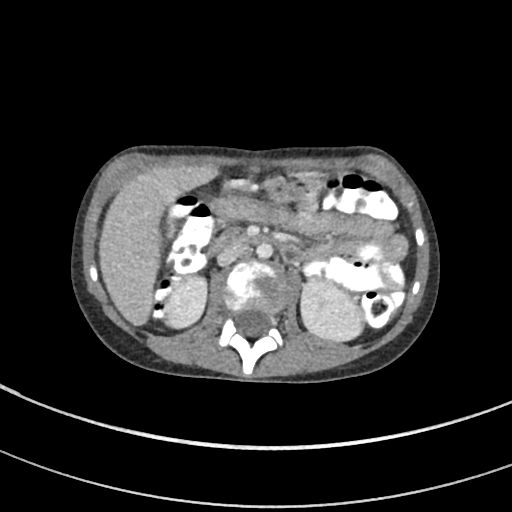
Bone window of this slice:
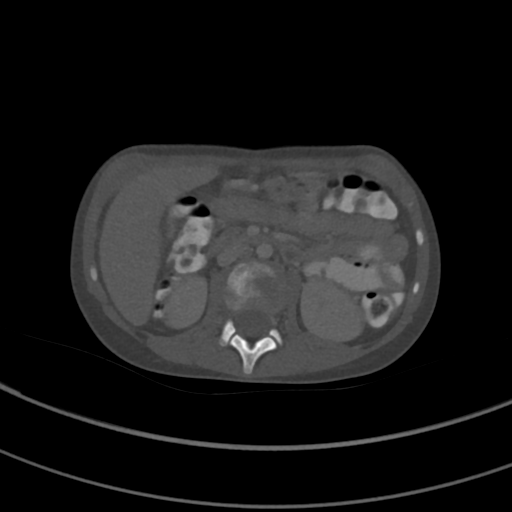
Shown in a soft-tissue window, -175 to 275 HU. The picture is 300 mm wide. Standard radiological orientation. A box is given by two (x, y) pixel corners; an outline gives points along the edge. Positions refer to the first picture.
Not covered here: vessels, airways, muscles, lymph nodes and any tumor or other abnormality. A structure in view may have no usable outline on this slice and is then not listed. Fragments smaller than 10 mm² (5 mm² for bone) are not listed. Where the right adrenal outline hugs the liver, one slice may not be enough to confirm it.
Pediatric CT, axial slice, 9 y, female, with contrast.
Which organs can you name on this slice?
Liver, stomach, duodenum, small bowel, large bowel, right kidney and left kidney.
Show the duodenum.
Outline (233, 226) (242, 227) (248, 236) (264, 234) (271, 236) (280, 242) (299, 246) (303, 251) (302, 259) (296, 265) (286, 264) (282, 261) (279, 253) (274, 246) (267, 241) (261, 241) (254, 244) (241, 242) (228, 243) (216, 255) (209, 257) (208, 251) (212, 242) (223, 231).
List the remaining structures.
Liver: outline (184, 164) (217, 165) (220, 171) (214, 178) (176, 195) (162, 209) (159, 217) (160, 254) (152, 287) (151, 310) (142, 324) (135, 325) (114, 303) (102, 275) (99, 243) (104, 221) (115, 196) (131, 179) (154, 168)
Stomach: outline (306, 170) (315, 170) (320, 174) (321, 187) (318, 195) (315, 197) (305, 201) (287, 204) (274, 201) (266, 193) (263, 186) (263, 181) (266, 178) (276, 174)
Small bowel: outline (215, 194) (243, 196) (280, 205) (296, 205) (317, 199) (318, 212) (362, 214) (373, 220) (392, 223) (397, 226) (396, 232) (409, 240) (407, 253) (399, 262) (405, 287) (370, 287) (356, 299) (329, 279) (305, 279) (300, 266) (311, 240) (309, 235) (258, 221) (237, 221) (219, 229) (217, 215) (208, 200)
Large bowel: outline (186, 193) (196, 194) (209, 205) (215, 216) (216, 228) (206, 249) (205, 266) (178, 282) (168, 297) (164, 319) (154, 320) (152, 318) (154, 298) (166, 253) (167, 210) (172, 200); outline (230, 173) (248, 174) (254, 176) (261, 185) (260, 194) (255, 197) (221, 191) (219, 189) (220, 182) (226, 174); outline (338, 169) (363, 172) (378, 179) (385, 186) (397, 206) (397, 218) (394, 220) (379, 219) (360, 212) (343, 212) (334, 207) (327, 210) (321, 209) (324, 177) (328, 172); outline (368, 289) (402, 291) (405, 293) (405, 301) (402, 308) (387, 324) (380, 328) (376, 328) (370, 325) (366, 321) (362, 312) (360, 297) (362, 293)
Right kidney: outline (195, 275) (203, 277) (207, 282) (207, 293) (203, 311) (200, 317) (193, 323) (179, 329) (175, 329) (170, 326) (167, 321) (167, 309) (170, 298) (175, 289) (184, 280)
Left kidney: outline (314, 279) (335, 284) (353, 297) (363, 320) (361, 331) (357, 336) (344, 341) (336, 341) (321, 337) (307, 328) (301, 316) (301, 295) (304, 285)
Bone: (90, 269)-(96, 279); outline (229, 320) (232, 322) (235, 331) (250, 346) (252, 346) (258, 340) (267, 335) (272, 329) (276, 330) (281, 338) (281, 342) (274, 349) (263, 353) (255, 361) (253, 368) (249, 373) (246, 373) (243, 369) (242, 358) (239, 352) (232, 345) (222, 345) (220, 343) (220, 337) (224, 325); outline (255, 262) (269, 267) (272, 270) (272, 273) (268, 274) (265, 272) (260, 272) (251, 281) (252, 287) (258, 293) (257, 295) (249, 297) (236, 309) (232, 304) (235, 301) (236, 297) (228, 288) (228, 277) (234, 268) (239, 264) (251, 264); (413, 283)-(419, 292); (416, 230)-(423, 243)
Body surface (skin): outline (151, 144) (202, 144) (255, 150) (359, 145) (389, 154) (420, 190) (437, 236) (437, 296) (420, 334) (396, 359) (375, 371) (313, 383) (263, 383) (171, 375) (139, 367) (117, 355) (94, 332) (74, 293) (70, 269) (74, 224) (84, 193) (102, 165) (125, 149)